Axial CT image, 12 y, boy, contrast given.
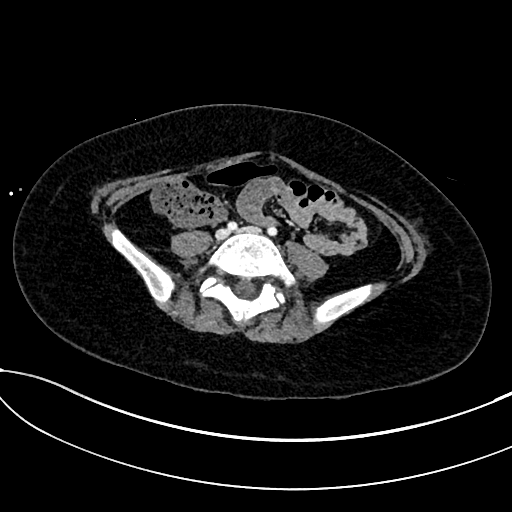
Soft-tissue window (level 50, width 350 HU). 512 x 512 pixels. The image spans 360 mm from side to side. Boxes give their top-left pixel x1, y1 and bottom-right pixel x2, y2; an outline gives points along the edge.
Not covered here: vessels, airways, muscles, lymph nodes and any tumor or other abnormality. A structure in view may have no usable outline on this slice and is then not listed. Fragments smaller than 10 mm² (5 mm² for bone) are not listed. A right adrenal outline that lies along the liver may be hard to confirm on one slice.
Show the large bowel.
Outline [179, 178, 184, 178, 196, 187, 218, 197, 227, 210, 227, 219, 194, 229, 182, 229, 173, 225, 164, 214, 154, 213, 149, 200, 150, 191, 160, 184]; x1=204 y1=160 x2=278 y2=186.
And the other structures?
Small bowel: outline [271, 176, 285, 183, 294, 178, 307, 184, 320, 184, 338, 193, 363, 218, 368, 231, 367, 246, 351, 255, 334, 256, 322, 255, 310, 249, 302, 241, 305, 234, 316, 232, 340, 242, 342, 240, 339, 235, 348, 231, 346, 224, 326, 220, 316, 214, 304, 229, 291, 221, 273, 196, 263, 203, 261, 212, 278, 220, 280, 226, 262, 227, 246, 221, 236, 210, 237, 195, 254, 180]
Bone: outline [115, 231, 119, 232, 134, 248, 169, 277, 172, 283, 172, 288, 165, 300, 159, 300, 152, 294, 140, 270, 114, 245, 112, 234]; outline [208, 278, 213, 278, 217, 284, 228, 288, 238, 299, 241, 300, 250, 302, 255, 300, 261, 294, 266, 284, 270, 285, 273, 288, 274, 293, 277, 295, 280, 294, 283, 299, 275, 307, 247, 318, 243, 317, 236, 319, 220, 299, 213, 296, 204, 295, 202, 293, 200, 289, 202, 284]; outline [238, 234, 254, 234, 269, 240, 277, 249, 283, 263, 293, 277, 292, 281, 288, 283, 280, 275, 272, 273, 265, 275, 230, 273, 213, 263, 211, 258, 214, 253, 229, 238]; outline [363, 286, 369, 287, 369, 292, 361, 302, 332, 319, 326, 321, 320, 321, 318, 319, 318, 309, 325, 302, 336, 296]
Body surface (skin): outline [208, 104, 253, 104, 337, 120, 398, 154, 451, 201, 477, 236, 487, 259, 491, 280, 489, 313, 483, 333, 473, 351, 458, 367, 409, 387, 373, 391, 345, 399, 243, 399, 184, 389, 110, 365, 67, 344, 40, 320, 22, 293, 12, 257, 16, 222, 34, 184, 59, 157, 90, 138, 166, 112]